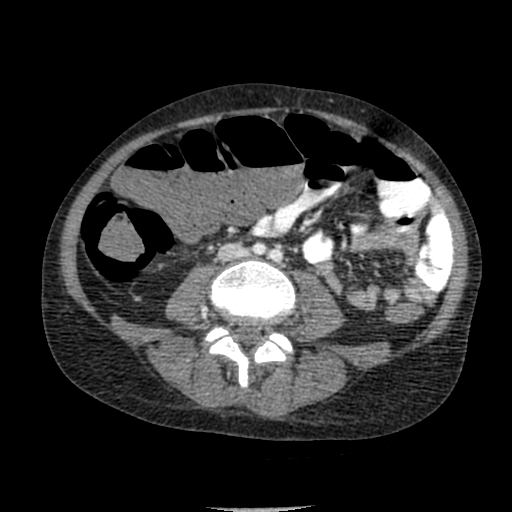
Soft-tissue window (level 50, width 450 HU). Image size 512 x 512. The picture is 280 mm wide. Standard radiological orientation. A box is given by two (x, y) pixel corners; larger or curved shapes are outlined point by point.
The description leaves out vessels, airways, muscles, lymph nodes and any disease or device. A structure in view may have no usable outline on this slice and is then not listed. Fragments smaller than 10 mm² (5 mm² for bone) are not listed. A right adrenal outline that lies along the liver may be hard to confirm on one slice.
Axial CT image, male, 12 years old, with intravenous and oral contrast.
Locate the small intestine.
Outline (289, 114) (318, 116) (359, 130) (398, 151) (426, 180) (445, 211) (452, 238) (449, 272) (435, 303) (427, 305) (401, 300) (381, 309) (361, 309) (339, 298) (307, 261) (302, 250) (304, 243) (316, 231) (323, 230) (335, 243) (335, 271) (345, 285) (355, 289) (397, 286) (404, 278) (407, 268) (404, 260) (360, 241) (359, 225) (376, 215) (380, 194) (355, 171) (330, 196) (301, 211) (285, 235) (261, 238) (252, 232) (251, 228) (263, 216) (289, 204) (306, 184) (306, 158) (283, 127) (283, 120); 54.0 cm².
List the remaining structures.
- Large intestine: outline (245, 113) (276, 118) (301, 137) (303, 182) (299, 192) (286, 203) (267, 209) (251, 225) (224, 223) (215, 233) (197, 242) (176, 242) (163, 254) (155, 255) (143, 276) (133, 283) (114, 285) (96, 272) (80, 248) (79, 226) (87, 204) (115, 168) (130, 153) (158, 136) (186, 126); (384, 303)-(425, 325); 72.3 cm²
- Bones: outline (215, 328) (222, 328) (227, 330) (228, 332) (224, 335) (229, 336) (237, 344) (240, 351) (247, 359) (247, 384) (245, 386) (242, 386) (239, 382) (239, 366) (235, 360) (223, 354) (210, 352) (209, 350) (211, 346) (224, 337) (222, 335) (211, 341) (207, 340) (206, 336); outline (250, 260) (269, 265) (287, 278) (294, 291) (292, 307) (265, 318) (235, 315) (213, 302) (211, 286) (214, 280) (226, 269); (255, 333)-(291, 362)
- Skin surface: outline (241, 83) (272, 83) (326, 90) (373, 104) (423, 138) (459, 187) (479, 239) (481, 279) (459, 377) (441, 405) (421, 421) (395, 433) (359, 440) (273, 441) (175, 429) (138, 419) (95, 399) (70, 381) (56, 363) (42, 320) (42, 262) (50, 226) (64, 197) (96, 156) (144, 116) (185, 96)